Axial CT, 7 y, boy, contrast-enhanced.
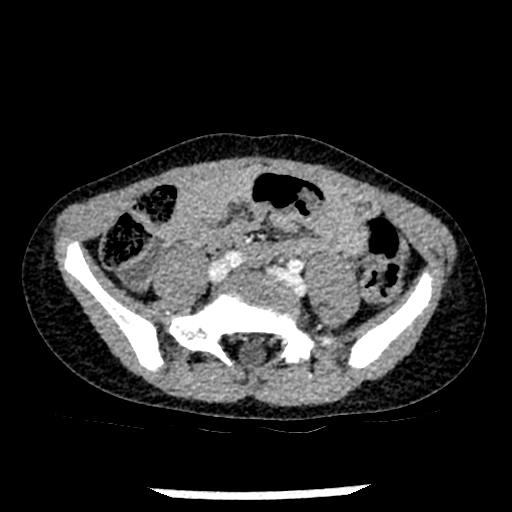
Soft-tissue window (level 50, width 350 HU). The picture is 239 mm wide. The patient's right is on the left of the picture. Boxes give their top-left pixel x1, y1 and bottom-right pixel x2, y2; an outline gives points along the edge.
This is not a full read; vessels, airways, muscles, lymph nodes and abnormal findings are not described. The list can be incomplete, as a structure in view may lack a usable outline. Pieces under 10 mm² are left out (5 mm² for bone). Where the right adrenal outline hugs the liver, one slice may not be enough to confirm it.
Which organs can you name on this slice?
Large intestine and small intestine.
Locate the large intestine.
Outline [161, 183, 172, 183, 177, 188, 177, 204, 172, 216, 156, 232, 153, 242, 144, 253, 115, 271, 106, 269, 100, 260, 99, 251, 104, 232, 142, 192]; x1=251 y1=172 x2=323 y2=216; x1=351 y1=200 x2=373 y2=214; outline [378, 214, 389, 216, 407, 243, 407, 264, 403, 271, 401, 291, 392, 303, 384, 307, 373, 307, 367, 304, 360, 293, 360, 281, 368, 267, 370, 258, 368, 231, 365, 223].
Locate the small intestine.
Outline [255, 164, 269, 168, 252, 179, 249, 198, 252, 203, 265, 205, 280, 214, 315, 216, 325, 201, 322, 184, 365, 196, 350, 202, 357, 216, 373, 212, 376, 208, 373, 200, 380, 210, 362, 221, 367, 246, 365, 255, 355, 258, 340, 251, 315, 254, 282, 252, 270, 263, 252, 267, 239, 248, 224, 252, 192, 243, 175, 243, 158, 256, 153, 280, 146, 291, 131, 289, 120, 280, 118, 271, 143, 256, 156, 241, 157, 234, 173, 218, 179, 204, 180, 180] with a hole [232, 200, 247, 201, 255, 213, 255, 220, 248, 222, 238, 217, 220, 228, 217, 222] with a hole [268, 211, 270, 221, 282, 231, 297, 231, 296, 222, 299, 221, 321, 237, 244, 244, 242, 235, 260, 229].
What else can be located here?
Bones: outline [74, 242, 77, 242, 89, 270, 100, 286, 118, 303, 148, 321, 154, 327, 157, 348, 163, 362, 154, 370, 148, 369, 139, 362, 128, 338, 116, 321, 94, 295, 65, 268, 64, 263, 68, 246]; outline [221, 295, 238, 298, 248, 306, 270, 310, 277, 315, 285, 314, 313, 343, 308, 357, 300, 357, 296, 362, 287, 361, 281, 355, 287, 343, 279, 334, 234, 331, 223, 333, 217, 340, 231, 362, 229, 365, 209, 351, 187, 348, 170, 333, 169, 328, 175, 317, 195, 315]; outline [425, 273, 431, 278, 431, 295, 427, 305, 373, 361, 363, 367, 354, 367, 350, 364, 352, 348, 357, 341, 368, 331, 393, 315, 407, 301]
Skin surface: outline [216, 133, 292, 134, 325, 142, 406, 184, 446, 211, 471, 248, 485, 292, 483, 334, 463, 370, 435, 393, 398, 409, 300, 421, 266, 421, 195, 415, 127, 401, 91, 385, 62, 363, 34, 325, 22, 289, 24, 255, 39, 222, 59, 199, 76, 188, 185, 140]